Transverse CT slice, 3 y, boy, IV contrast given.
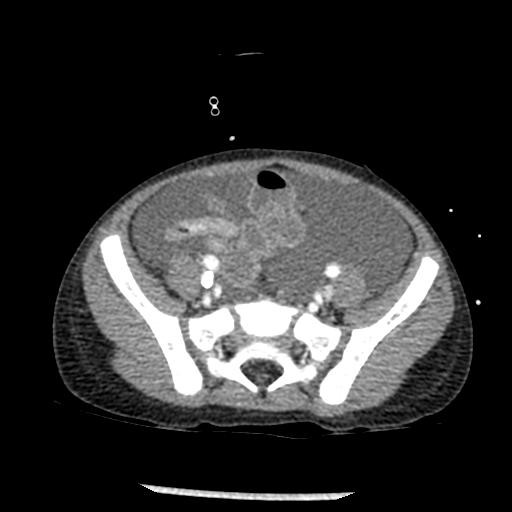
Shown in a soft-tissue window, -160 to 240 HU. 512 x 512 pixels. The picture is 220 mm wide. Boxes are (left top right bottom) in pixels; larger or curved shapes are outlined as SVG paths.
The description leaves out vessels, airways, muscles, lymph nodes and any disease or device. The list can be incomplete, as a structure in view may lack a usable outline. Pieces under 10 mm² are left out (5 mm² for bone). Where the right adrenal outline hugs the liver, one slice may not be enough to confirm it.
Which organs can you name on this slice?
Small intestine and large intestine.
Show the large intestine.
Outline M260 168L278 171L293 184L296 190L295 210L305 226V235L298 244L278 248L272 257H263L254 285L236 287L222 276L220 257L238 240L242 220L254 217L248 199L254 174Z.
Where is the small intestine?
Outline M207 192L222 198L227 203V210L239 225L237 236L231 238L219 253L213 252L205 245V237L203 235L181 240L166 239L164 232L174 222L195 217H214L216 215L206 206L205 194Z.
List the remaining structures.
- Skeleton: outline M111 235L119 237L127 266L145 297L159 311L177 318L185 350L201 375V387L195 393L184 394L175 388L168 362L150 326L120 291L110 275L100 245Z; outline M223 307L227 308L233 318V329L227 333L220 335L213 342L212 347L204 351L199 348L191 339L189 333V321L193 318H200L211 314Z; outline M254 342L270 344L279 352L286 354L299 369L312 364L315 368V374L310 379L307 378L304 381L298 380L286 383L269 391L268 387L283 374L284 368L274 358L252 356L239 366L243 375L257 388L255 391H252L234 379L212 373L208 368L207 359L210 356L221 362L228 363L242 349Z; outline M263 300H267L280 306L295 308L297 310V312L291 316L288 326L284 332L272 336H257L247 333L242 327L240 323V315L234 307L238 304H248Z; outline M305 313L311 314L323 324L333 328H337L340 332L339 339L336 345L322 360L314 359L312 357L311 351L308 348V345L294 335V327L296 322Z; outline M426 256L432 259L438 268L423 299L406 318L374 346L355 376L345 398L337 404L325 402L320 395V385L328 373L341 361L352 331L369 327L394 306Z
- Outer skin contour: outline M240 148L312 151L354 162L397 189L429 222L443 242L460 279L472 323L469 371L459 392L445 407L419 421L389 430L335 433L307 425L210 426L172 430L96 408L80 400L66 387L54 356L53 313L64 272L84 236L113 203L151 176L193 158Z